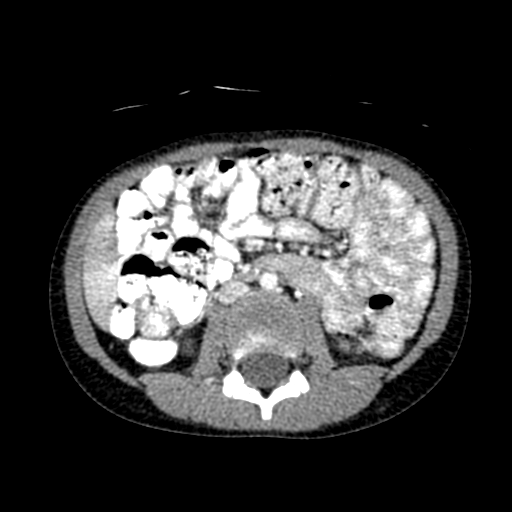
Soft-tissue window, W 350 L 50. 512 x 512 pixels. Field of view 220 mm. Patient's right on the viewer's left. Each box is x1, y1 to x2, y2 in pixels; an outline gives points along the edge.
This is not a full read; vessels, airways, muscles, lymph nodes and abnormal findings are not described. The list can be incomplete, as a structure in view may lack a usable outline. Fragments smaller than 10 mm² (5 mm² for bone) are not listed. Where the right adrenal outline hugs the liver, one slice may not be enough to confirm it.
Pediatric CT, axial slice, 5-year-old boy, IV and oral contrast given.
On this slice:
[{"structure": "liver", "location": ["outline [106, 208, 111, 210, 114, 219, 116, 248, 113, 302, 107, 329, 98, 324, 90, 313, 83, 288, 86, 245, 95, 223]"], "area": "about 5.6 cm² on this slice"},
{"structure": "small intestine", "location": ["outline [207, 156, 242, 159, 259, 185, 259, 205, 271, 220, 297, 218, 327, 231, 343, 229, 352, 220, 358, 203, 387, 178, 399, 183, 424, 209, 435, 241, 436, 270, 427, 303, 424, 306, 392, 291, 371, 291, 363, 304, 364, 327, 353, 336, 338, 331, 328, 332, 322, 317, 322, 302, 272, 270, 262, 271, 249, 282, 228, 280, 210, 301, 210, 279, 215, 263, 213, 245, 205, 237, 192, 233, 177, 235, 159, 259, 142, 249, 130, 250, 116, 271, 116, 202, 119, 195, 159, 165, 178, 166]"], "area": "about 53.4 cm² on this slice"},
{"structure": "large intestine", "location": ["outline [184, 236, 201, 238, 210, 245, 212, 266, 204, 314, 182, 334, 177, 352, 169, 362, 156, 367, 145, 366, 134, 360, 126, 343, 110, 331, 118, 274, 129, 254, 144, 253, 159, 262, 171, 245]", "outline [256, 146, 322, 155, 339, 154, 371, 167, 381, 181, 355, 203, 351, 217, 339, 228, 322, 227, 293, 215, 273, 218, 262, 207, 263, 186, 244, 158]", "outline [376, 292, 384, 292, 408, 300, 418, 305, 423, 311, 419, 330, 406, 343, 402, 353, 394, 358, 376, 358, 366, 353, 359, 354, 355, 350, 357, 344, 368, 332, 368, 322, 365, 316, 366, 300, 369, 295]"], "area": "about 36.9 cm² on this slice"},
{"structure": "right kidney", "location": ["x1=180 y1=338 x2=196 y2=357"]},
{"structure": "left kidney", "location": ["x1=338 y1=340 x2=350 y2=353"]},
{"structure": "skeleton", "location": ["outline [233, 370, 240, 374, 243, 382, 248, 387, 256, 390, 264, 399, 267, 399, 275, 389, 285, 385, 295, 371, 298, 371, 304, 377, 307, 382, 308, 389, 305, 392, 301, 392, 297, 396, 287, 397, 276, 402, 271, 408, 271, 416, 268, 419, 264, 419, 262, 417, 261, 408, 257, 403, 237, 399, 224, 394, 224, 379]"]},
{"structure": "outer skin contour", "location": ["outline [282, 128, 317, 130, 384, 146, 420, 166, 445, 192, 463, 225, 471, 264, 467, 324, 449, 368, 426, 395, 394, 417, 365, 429, 325, 438, 190, 435, 140, 425, 106, 410, 79, 386, 69, 372, 56, 345, 50, 322, 48, 290, 52, 257, 73, 207, 83, 193, 111, 168, 167, 142, 208, 132]"]}]